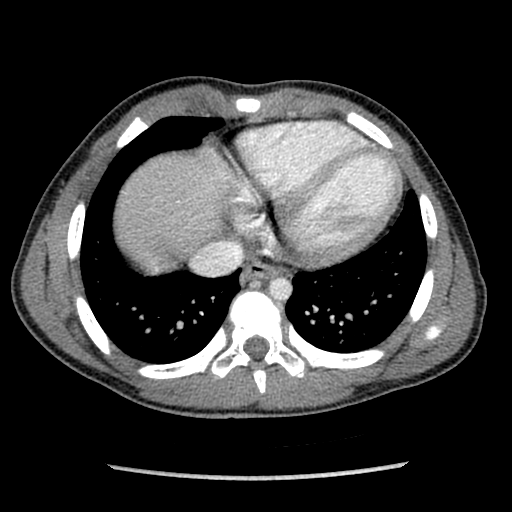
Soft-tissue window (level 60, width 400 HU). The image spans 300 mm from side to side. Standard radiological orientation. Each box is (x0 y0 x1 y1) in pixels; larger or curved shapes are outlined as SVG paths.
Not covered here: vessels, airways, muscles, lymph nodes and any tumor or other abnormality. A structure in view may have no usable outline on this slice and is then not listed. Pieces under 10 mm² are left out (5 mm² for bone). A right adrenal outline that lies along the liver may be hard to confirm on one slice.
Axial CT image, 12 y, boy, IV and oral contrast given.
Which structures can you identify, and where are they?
Right lung at outline M164 118H216L222 123L209 129L193 145L163 149L149 155L126 175L115 194L109 218L116 262L140 278H161L186 272L215 280L236 274L239 287L232 294L219 326L198 351L180 358L144 359L126 352L96 318L82 275V238L90 202L113 160L133 140Z with a hole M141 312L146 319L137 322L135 320Z with a hole M180 318L184 320L185 327L174 343L167 330Z; about 51.6 cm² on this slice. Liver at outline M202 145L214 148L220 156L223 190L238 233L200 246L178 269L145 275L121 250L114 236L113 216L120 190L131 174L150 158Z; about 39.3 cm² on this slice. Heart: outline M300 119H332L353 128L395 159L402 180L399 205L383 232L347 259L316 269L290 267L254 242L239 227L232 214L223 178L222 152L230 136L252 126Z; about 72.7 cm² on this slice. Spinal canal at (244 335 268 359). Esophagus: (245 262 276 280); about 1.6 cm² on this slice. Left lung at outline M411 191L417 200L425 238V264L417 290L404 315L387 335L372 345L346 347L342 345L344 340L341 338L334 347H319L308 341L286 313V304L294 293L293 280L300 273L338 266L377 244L396 223Z with a hole M373 296L379 302L370 307L368 302Z with a hole M312 303L320 308L313 316L319 321L314 326L303 314Z with a hole M346 311L354 315V320L342 327L340 336L337 333L339 327L330 324L327 316L334 313L339 318Z; about 37.6 cm² on this slice. The skeleton is at (67 204 84 258); outline M79 297L85 301L105 334L108 342V353H105L96 345L83 326L76 305V301Z; outline M137 117L147 127L125 144L118 146V140Z; outline M220 329H222L225 334V344L211 358L203 371H197L173 378H151L143 375L139 371L149 365L172 364L196 355L212 340Z; outline M254 291L265 295L279 310L281 342L304 363L301 377L291 375L276 361L268 363L265 356L270 348L269 342L257 334L247 338L242 346L249 357L246 365L234 366L223 377L212 372L213 363L230 347L233 341L232 332L235 326L230 313L234 302L240 295Z; (236 98 260 112); (254 370 265 392); outline M290 326L307 343L315 349L324 352L333 354H358L370 350H377L382 352V355L373 363L357 368H336L320 365L313 366L290 342Z; outline M351 112L361 116L380 129L386 135L392 146L386 147L382 145L365 132L350 123L347 119L348 115Z; outline M430 270L433 275L432 292L423 313L418 319L414 321L410 315V310L422 280Z; (420 194 437 237); (426 326 439 338). Outer skin contour: outline M179 76H210L246 84L280 80L328 82L364 94L397 116L415 135L445 180L477 253L485 282L486 309L477 341L465 358L448 371L418 385L332 411L293 417L206 419L165 413L130 401L71 369L41 345L16 311L11 294V276L42 194L69 155L109 111L133 93Z.